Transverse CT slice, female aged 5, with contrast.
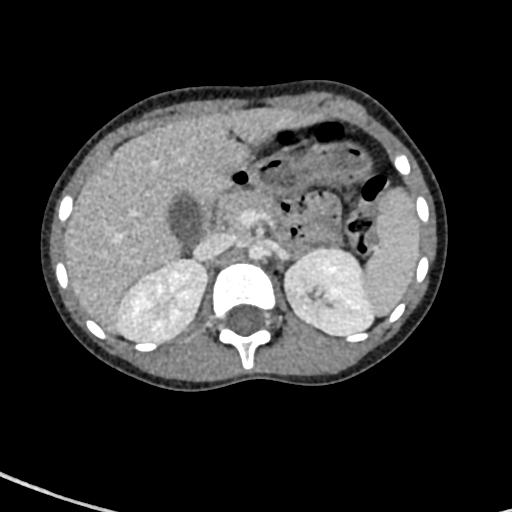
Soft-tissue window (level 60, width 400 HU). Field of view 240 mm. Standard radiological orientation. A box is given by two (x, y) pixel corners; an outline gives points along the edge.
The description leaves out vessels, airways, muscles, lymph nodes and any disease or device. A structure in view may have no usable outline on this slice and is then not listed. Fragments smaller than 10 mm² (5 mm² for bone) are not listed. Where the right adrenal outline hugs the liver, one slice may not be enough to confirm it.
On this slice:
- Liver: outline (262, 107) (306, 110) (323, 116) (303, 125) (281, 127) (258, 142) (244, 162) (229, 173) (230, 187) (220, 190) (207, 210) (189, 191) (175, 192) (167, 201) (163, 215) (165, 229) (179, 247) (179, 255) (136, 277) (118, 301) (114, 315) (117, 334) (103, 329) (76, 298) (65, 261) (65, 231) (74, 204) (87, 182) (119, 148) (152, 130) (205, 114)
- Right kidney: outline (181, 259) (198, 262) (207, 271) (205, 288) (191, 321) (176, 335) (160, 342) (136, 342) (122, 335) (117, 329) (116, 317) (127, 290) (142, 276)
- Gallbladder: (166, 193)-(205, 252)
- Duodenum: outline (241, 168) (245, 168) (248, 170) (257, 188) (252, 190) (237, 191) (229, 195) (225, 199) (221, 207) (220, 229) (215, 232) (208, 231) (207, 215) (214, 200) (220, 192) (228, 190) (233, 186) (230, 176) (234, 171)
- Pancreas: outline (254, 191) (266, 194) (274, 201) (276, 206) (275, 217) (269, 215) (258, 207) (249, 206) (244, 208) (239, 214) (239, 220) (246, 228) (246, 233) (244, 235) (230, 233) (224, 230) (222, 228) (222, 216) (223, 208) (227, 200) (235, 194)
- Spinal canal: (226, 304)-(264, 335)
- Stomach: outline (349, 140) (361, 141) (373, 152) (370, 170) (353, 183) (322, 183) (290, 193) (271, 194) (257, 183) (252, 174) (253, 165) (271, 152) (304, 150) (314, 145)
- Large intestine: (273, 118)-(348, 146); outline (375, 171) (385, 173) (390, 182) (377, 202) (377, 242) (370, 252) (361, 259) (354, 253) (343, 232) (343, 221) (347, 212) (358, 199) (358, 187) (360, 183)
- Small intestine: outline (311, 189) (324, 189) (339, 196) (343, 214) (340, 228) (345, 244) (342, 247) (314, 248) (296, 257) (282, 246) (280, 240) (278, 198)
- Left kidney: outline (328, 248) (349, 253) (359, 266) (374, 318) (370, 326) (357, 333) (334, 335) (310, 325) (298, 317) (286, 297) (284, 281) (288, 269) (305, 255)
- Spleen: outline (395, 188) (404, 190) (415, 208) (418, 223) (417, 258) (411, 279) (399, 300) (387, 314) (379, 315) (368, 295) (363, 272) (380, 245) (380, 199) (386, 192)
- Bones: (56, 263)-(67, 287); (59, 196)-(72, 220); (86, 320)-(105, 338); (136, 343)-(155, 351); (213, 264)-(274, 317); outline (223, 329) (228, 329) (243, 337) (249, 336) (260, 330) (265, 330) (269, 333) (270, 338) (266, 342) (260, 343) (255, 347) (253, 351) (253, 364) (250, 368) (245, 368) (242, 363) (242, 359) (238, 349) (232, 343) (223, 342) (219, 338) (221, 331); (347, 333)-(367, 341); (389, 304)-(404, 321); (395, 155)-(409, 174); (416, 197)-(428, 221); (416, 257)-(428, 281)
- Skin surface: outline (309, 79) (347, 84) (375, 99) (405, 130) (435, 176) (446, 213) (447, 250) (435, 297) (415, 329) (397, 348) (366, 370) (347, 379) (321, 385) (258, 379) (207, 390) (173, 390) (127, 375) (87, 350) (68, 329) (50, 297) (40, 254) (42, 219) (48, 198) (74, 155) (117, 114) (161, 92) (192, 86) (260, 85)